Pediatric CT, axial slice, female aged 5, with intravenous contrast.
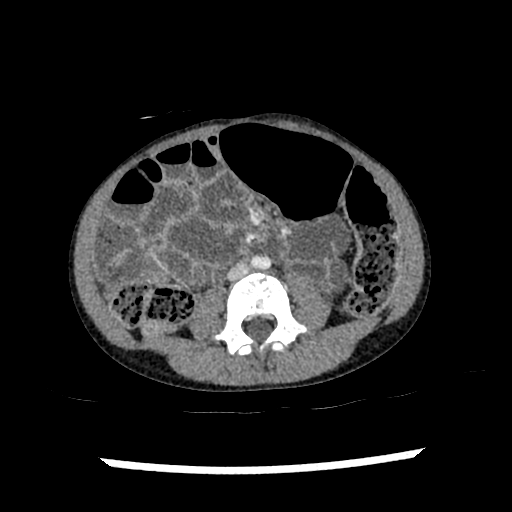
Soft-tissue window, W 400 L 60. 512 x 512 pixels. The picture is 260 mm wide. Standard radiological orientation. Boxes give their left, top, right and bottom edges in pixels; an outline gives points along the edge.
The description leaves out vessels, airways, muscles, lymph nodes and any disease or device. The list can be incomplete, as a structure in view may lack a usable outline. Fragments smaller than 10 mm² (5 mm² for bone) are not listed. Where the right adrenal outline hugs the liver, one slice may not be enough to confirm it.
Structures:
Small intestine at outline (207, 134) (216, 136) (223, 162) (259, 206) (247, 208) (249, 220) (256, 227) (243, 239) (244, 242) (266, 242) (269, 230) (274, 226) (279, 228) (276, 237) (282, 240) (291, 234) (295, 224) (331, 215) (343, 220) (349, 242) (343, 259) (345, 287) (338, 296) (324, 299) (305, 278) (267, 256) (255, 254) (248, 261) (232, 265) (223, 281) (202, 293) (186, 285) (143, 278) (126, 278) (107, 285) (99, 282) (92, 262) (91, 241) (102, 209) (124, 172) (134, 164) (152, 184) (159, 184) (164, 179) (164, 170) (155, 154) (174, 144); left=140, top=324, right=179, bottom=337. The large intestine is at outline (131, 280) (178, 285) (189, 289) (197, 303) (194, 314) (189, 320) (182, 323) (149, 322) (127, 329) (111, 312) (103, 290) (113, 284); left=138, top=158, right=163, bottom=183; outline (242, 121) (332, 140) (352, 155) (354, 165) (363, 164) (376, 178) (393, 210) (399, 240) (395, 290) (388, 303) (376, 314) (369, 318) (354, 317) (344, 307) (344, 300) (354, 285) (352, 265) (356, 253) (354, 233) (344, 212) (346, 187) (335, 211) (306, 221) (286, 219) (269, 200) (246, 186) (222, 157) (218, 139) (220, 131). The bones are at outline (253, 274) (271, 276) (279, 283) (287, 295) (292, 317) (306, 330) (299, 332) (292, 341) (283, 344) (281, 349) (274, 349) (272, 346) (275, 343) (266, 343) (266, 340) (277, 326) (276, 317) (272, 313) (247, 315) (240, 326) (252, 340) (249, 344) (250, 351) (246, 354) (240, 354) (237, 350) (231, 353) (226, 341) (215, 337) (226, 326) (227, 301) (232, 288) (242, 278). Skin surface at outline (268, 113) (297, 116) (318, 124) (380, 164) (403, 187) (417, 210) (429, 247) (429, 286) (417, 319) (399, 341) (374, 360) (339, 377) (306, 386) (256, 391) (201, 391) (161, 383) (128, 369) (95, 342) (74, 304) (68, 261) (72, 234) (82, 208) (106, 179) (156, 140) (200, 122) (229, 122).